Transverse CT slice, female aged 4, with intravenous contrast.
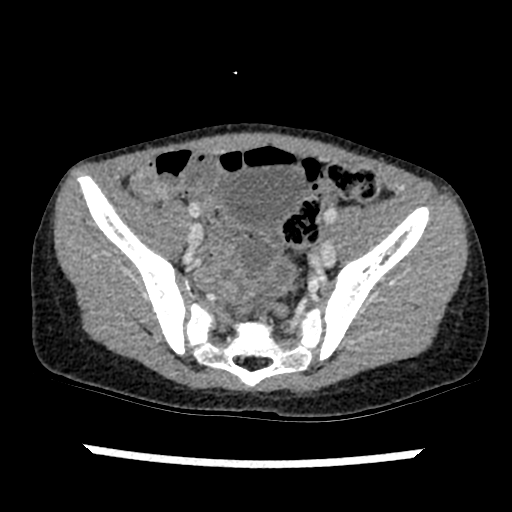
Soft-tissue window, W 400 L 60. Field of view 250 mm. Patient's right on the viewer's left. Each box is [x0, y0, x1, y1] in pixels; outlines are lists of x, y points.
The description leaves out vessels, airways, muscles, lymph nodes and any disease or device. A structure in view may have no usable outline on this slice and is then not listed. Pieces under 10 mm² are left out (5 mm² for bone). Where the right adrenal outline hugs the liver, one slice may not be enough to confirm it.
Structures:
Small intestine: outline 263,144 317,158 323,164 315,180 305,185 300,170 294,165 258,166 232,173 221,184 221,209 227,220 238,228 276,224 284,255 296,264 295,279 284,297 255,297 224,304 211,292 199,288 192,275 202,262 200,250 206,237 202,211 193,201 171,195 156,175 153,159 159,153 183,148 217,152; 29.1 cm². Large intestine at outline 150,158 152,161 153,173 166,188 168,194 163,201 154,204 145,203 137,198 133,193 130,185 130,178 132,174; outline 255,299 265,299 280,302 287,305 290,309 290,312 283,319 263,313 249,315 240,319 235,316 234,310 236,307; outline 334,160 373,167 380,177 379,195 366,202 340,197 338,203 329,205 321,215 322,232 319,241 308,249 289,249 282,240 278,224 296,208 306,187 318,179 323,167; 14.9 cm². Urinary bladder at outline 276,166 293,167 299,172 302,190 295,205 285,216 273,223 250,227 234,224 226,215 222,204 222,188 226,179 247,170; 9.5 cm². Bones at outline 81,176 89,176 129,230 173,268 175,283 185,308 182,354 177,353 166,340 139,270 92,217 77,179; outline 193,304 198,305 211,317 206,341 221,351 239,335 238,325 247,322 264,325 269,329 268,336 283,352 291,351 301,344 302,321 315,309 320,312 319,340 314,347 308,348 311,358 304,369 271,375 254,385 248,385 235,374 200,362 195,356 194,351 202,345 191,345 186,332 with a hole 237,354 269,357 272,362 265,368 251,372 233,362 232,358; outline 419,207 426,207 428,210 428,220 419,239 373,285 340,342 326,358 320,359 320,349 326,334 325,309 335,289 338,274 348,263 371,251. Skin surface: outline 231,123 264,123 333,134 415,164 451,186 465,206 477,233 488,280 487,338 479,360 468,374 443,387 376,409 335,417 286,417 158,405 78,383 43,365 31,336 31,257 38,226 63,176 80,161 97,154 198,128.